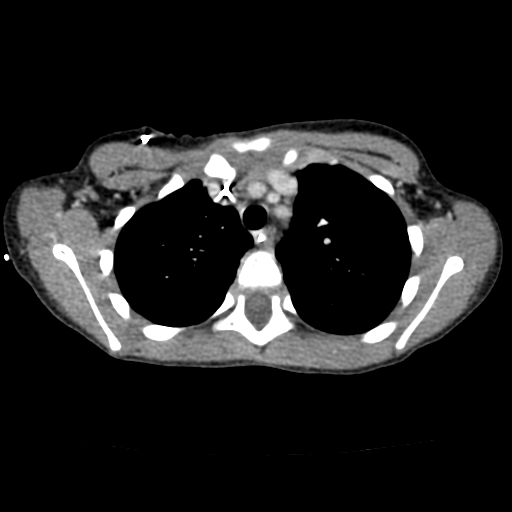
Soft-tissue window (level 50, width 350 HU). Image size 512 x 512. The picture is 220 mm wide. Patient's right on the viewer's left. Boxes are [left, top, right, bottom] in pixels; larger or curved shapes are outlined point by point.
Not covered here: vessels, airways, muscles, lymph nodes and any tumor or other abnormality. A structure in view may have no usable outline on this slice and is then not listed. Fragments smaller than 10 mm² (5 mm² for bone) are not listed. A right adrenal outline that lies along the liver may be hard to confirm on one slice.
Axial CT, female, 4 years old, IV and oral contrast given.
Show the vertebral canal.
Outline 255,292 261,292 264,294 267,297 271,307 267,320 264,323 260,324 249,321 245,313 246,301 250,295.
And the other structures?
- Right lung: outline 192,181 199,183 199,188 205,191 213,204 232,208 237,213 239,225 251,243 239,256 233,278 221,302 211,313 194,323 166,325 138,311 127,299 114,265 116,246 126,225 139,212
- Left lung: outline 313,162 342,164 355,170 386,193 398,205 405,219 412,254 409,274 392,312 378,325 362,333 328,334 303,321 286,289 276,258 278,241 292,214 297,190 295,173
- Esophagus: [253, 225, 278, 248]
- Bone: outline 56,244 63,244 72,251 78,264 81,276 89,290 100,315 120,344 119,349 114,350 110,347 108,337 100,325 87,298 86,293 73,270 63,260 58,259 53,254 52,249; [99, 250, 112, 275]; [109, 293, 128, 318]; [115, 207, 134, 228]; [143, 325, 178, 340]; [159, 174, 183, 197]; [204, 154, 233, 177]; [215, 293, 233, 315]; outline 240,295 244,297 244,315 257,331 260,331 266,326 272,317 273,296 277,296 279,298 279,306 281,311 290,323 291,327 263,344 257,344 250,341 239,331 233,329 218,329 216,326 229,316 235,309 238,297; [234, 138, 269, 151]; outline 257,252 266,252 272,256 272,259 280,274 280,280 277,284 267,286 243,286 238,281 239,273 244,262 248,257; [283, 296, 294, 312]; [284, 150, 296, 163]; [364, 322, 395, 342]; [370, 175, 393, 193]; outline 452,256 457,256 461,258 463,262 462,268 447,278 439,289 431,306 408,336 404,345 401,348 396,347 396,344 403,333 426,304 440,279 447,260; [402, 276, 419, 305]; [408, 226, 423, 254]
- Body surface (skin): outline 319,119 368,120 399,131 416,145 440,180 485,206 499,228 501,264 496,280 482,302 451,331 397,363 356,374 312,374 266,367 176,367 120,359 98,348 56,318 1,248 1,209 12,192 31,178 69,166 93,142 107,134 133,128 207,134